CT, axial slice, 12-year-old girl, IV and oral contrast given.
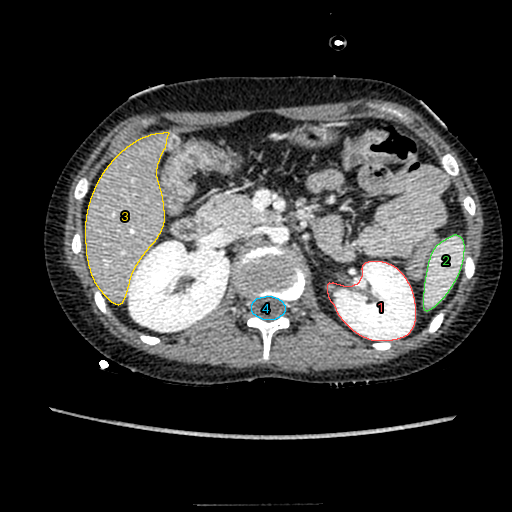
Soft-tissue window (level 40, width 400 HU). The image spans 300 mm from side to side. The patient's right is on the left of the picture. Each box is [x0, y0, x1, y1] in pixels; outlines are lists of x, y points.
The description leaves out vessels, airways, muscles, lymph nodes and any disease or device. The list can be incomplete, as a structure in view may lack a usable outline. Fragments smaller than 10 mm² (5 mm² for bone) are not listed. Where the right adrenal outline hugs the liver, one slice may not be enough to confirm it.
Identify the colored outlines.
1: left kidney
2: spleen
3: liver
4: spinal canal
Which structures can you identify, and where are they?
Liver at outline 163,132 169,133 156,169 163,201 163,226 135,266 125,297 118,305 102,293 90,272 85,243 88,205 102,173 122,150 142,137. The right kidney is at outline 168,241 182,244 189,252 213,250 222,254 229,260 229,272 223,296 209,313 182,329 162,332 135,321 129,312 128,298 132,278 140,262 156,246. Large intestine: outline 189,141 214,144 230,153 237,160 237,164 227,172 216,170 195,171 191,176 195,187 193,195 183,205 171,210 167,204 167,191 162,180 162,171 172,151 178,145; [338, 125, 418, 169]; outline 432,235 435,235 437,237 437,241 427,256 423,273 419,279 411,279 406,273 407,264 420,244. The gallbladder is at [168, 134, 179, 149]. Duodenum: [171, 218, 206, 239]. Pancreas: [197, 193, 273, 226]. Spinal canal: [251, 296, 285, 319]. Stomach: [290, 125, 338, 147]. Small intestine: [307, 169, 344, 191]; outline 411,161 434,166 449,177 450,183 441,194 447,221 425,236 407,256 369,257 356,253 353,261 344,264 324,253 314,240 312,223 315,218 340,214 345,222 342,240 346,243 374,223 378,206 398,197 368,195 358,182 359,168 367,163 378,163 393,172. Left kidney at outline 368,261 382,261 393,265 404,275 411,287 415,321 410,332 403,337 371,340 359,335 341,319 328,297 329,282 344,286 356,284 362,275 362,265. Spleen at [423, 234, 464, 311]. The bones are at [72, 236, 80, 251]; [75, 180, 87, 198]; [95, 293, 105, 310]; [142, 336, 158, 343]; [246, 248, 265, 258]; outline 251,318 258,318 265,322 272,322 279,318 285,318 288,321 288,325 286,327 279,328 272,334 269,343 269,352 267,357 264,356 264,339 261,331 258,328 248,324 248,321; outline 298,274 301,274 303,276 304,286 301,294 295,299 281,299 274,295 265,293 280,293 289,289 296,283; [375, 342, 389, 349]; [430, 315, 442, 331]; [442, 155, 457, 174]; [464, 198, 475, 213]; [466, 258, 473, 276]. The skin surface is at outline 218,76 349,76 380,80 408,92 428,106 469,151 485,173 497,203 503,234 503,259 497,287 485,313 448,355 416,373 381,383 329,385 268,378 194,387 165,383 141,375 104,356 78,332 54,294 44,258 46,213 62,170 88,135 131,96 161,84.